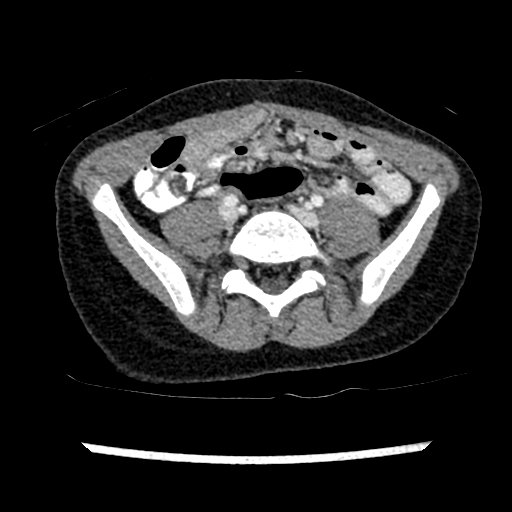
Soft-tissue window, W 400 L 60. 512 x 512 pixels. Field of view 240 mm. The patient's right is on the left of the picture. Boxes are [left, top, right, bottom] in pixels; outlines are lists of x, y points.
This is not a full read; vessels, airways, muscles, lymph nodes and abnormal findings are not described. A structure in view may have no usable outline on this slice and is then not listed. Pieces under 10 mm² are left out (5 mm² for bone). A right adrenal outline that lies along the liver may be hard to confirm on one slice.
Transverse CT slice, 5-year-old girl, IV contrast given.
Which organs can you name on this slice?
Small bowel and large bowel.
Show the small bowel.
Outline 258,107 269,114 246,140 252,146 252,155 224,164 217,173 217,185 223,189 220,195 188,199 160,214 150,211 138,201 132,178 147,155 163,139 172,134 234,122; [261, 134, 285, 149]; outline 309,126 353,138 370,146 409,180 412,186 410,199 385,217 379,218 372,209 352,195 342,193 324,197 315,187 330,185 336,173 346,174 354,181 369,178 358,171 353,162 344,155 326,161 313,159 306,150 306,131; area 27.0 cm².
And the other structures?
- Large bowel: outline 273,163 294,164 303,170 305,186 297,196 279,202 256,205 244,201 229,187 218,184 218,175 222,170 232,168 253,169; area 6.1 cm²
- Bone: outline 104,184 110,187 120,211 130,226 149,244 171,259 181,270 194,303 194,308 190,313 184,314 178,311 166,287 134,249 118,225 95,207 93,204 94,197; outline 237,269 244,273 245,278 251,284 264,293 270,295 278,295 282,293 297,281 307,270 313,270 319,273 323,277 325,283 322,284 317,281 317,287 314,290 303,293 294,298 284,305 276,316 272,316 266,307 251,296 241,292 228,292 222,287 224,276 229,271; outline 272,211 286,214 299,222 320,255 302,255 289,261 265,262 233,253 230,246 247,222 258,214; outline 428,184 435,188 439,203 426,218 411,247 389,276 380,294 371,303 365,303 361,299 363,289 362,277 365,268 404,229 420,204
- Body surface (skin): outline 224,78 305,78 333,84 436,137 457,152 468,165 481,195 481,221 475,253 455,302 418,341 390,355 350,365 190,386 164,386 136,380 111,366 98,351 74,310 60,266 54,208 59,172 74,148 100,128 174,90